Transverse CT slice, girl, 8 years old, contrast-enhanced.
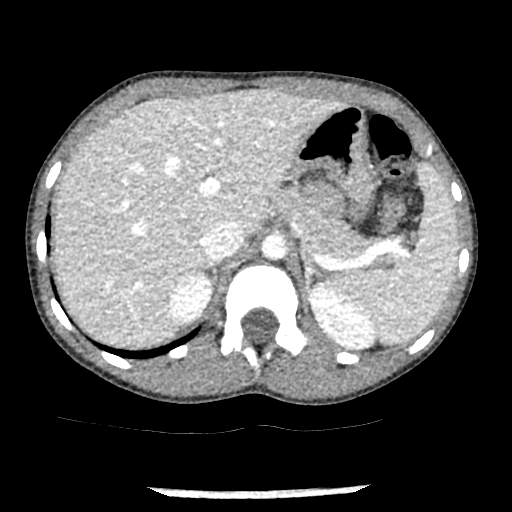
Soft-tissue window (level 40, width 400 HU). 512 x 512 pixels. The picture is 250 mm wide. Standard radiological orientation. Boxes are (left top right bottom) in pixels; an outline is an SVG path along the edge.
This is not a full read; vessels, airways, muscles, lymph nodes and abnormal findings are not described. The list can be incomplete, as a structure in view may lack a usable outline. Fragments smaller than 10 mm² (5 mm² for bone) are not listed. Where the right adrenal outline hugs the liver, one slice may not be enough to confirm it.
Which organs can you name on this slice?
Liver, right lung, right kidney, right adrenal, vertebral canal, pancreas, stomach, small bowel, left adrenal, left kidney, spleen and large bowel.
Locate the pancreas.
Outline M284 186L295 187L299 190L306 206L324 213L348 233L365 239V249L358 255L347 259L325 257L312 251L298 223L295 221L286 222L274 207L273 196Z; (372 252 401 267); area 8.1 cm².
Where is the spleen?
Outline M423 160L437 172L455 211L457 264L447 295L431 321L411 339L385 345L379 341L369 316L326 278L335 272L390 269L412 256L425 203L418 178V165Z; area 23.5 cm².
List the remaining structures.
- Liver: outline M242 90L276 91L347 103L324 112L305 130L271 196L266 219L260 227L245 233L237 221L221 220L197 238L207 266L180 271L171 281L166 296L165 320L176 330V337L152 348L136 349L111 345L90 336L68 312L60 293L56 268L58 190L71 157L99 128L143 102L160 98L190 99Z; area 100.2 cm²
- Right lung: outline M182 340L181 342L163 352L155 355H149L146 357H127L116 352H147L150 350L166 347L168 345L177 343Z
- Right kidney: (167 270 213 328); area 4.8 cm²
- Right adrenal: (211 267 217 285)
- Vertebral canal: (240 308 278 344)
- Stomach: outline M347 105L363 109L367 142L363 154L375 187L371 208L361 223L354 222L346 214L349 200L324 167L309 168L296 177L290 174L307 130L324 114Z; area 13.0 cm²
- Small bowel: outline M310 177L320 178L328 181L344 195L347 201L344 215L350 222L357 226L358 233L356 234L348 231L331 215L306 203L302 192L301 183L303 179Z; area 3.6 cm²
- Left adrenal: (304 261 315 295)
- Left kidney: outline M320 282L329 284L369 319L375 331V339L369 346L359 350H348L336 345L326 337L316 320L309 299L310 290Z; area 6.7 cm²
- Large bowel: outline M374 112L385 114L395 120L407 133L414 148V163L409 175L405 200L406 217L402 228L394 233H382L375 230L380 210L386 199V192L380 170L367 145L366 117Z; area 9.2 cm²
- Bone: (36 231 46 261); (46 162 61 187); (50 299 71 329); (101 352 130 368); (169 345 187 358); outline M258 265L271 266L284 272L293 286L297 298L295 324L306 338L305 344L296 354L276 342L275 335L280 326L278 318L272 310L261 305L251 308L240 319L243 334L240 350L233 349L227 354L221 351L229 286L242 270Z; (243 348 257 366); (337 351 358 364); (409 330 433 353); (451 182 461 200); (458 249 468 272)
- Body surface (skin): outline M161 70H300L351 76L394 90L421 114L463 177L477 224V263L471 288L454 324L425 359L389 383L337 403L306 405L263 395L173 403L138 395L103 379L76 362L57 344L40 318L28 273L26 222L34 182L58 139L92 101L128 78Z